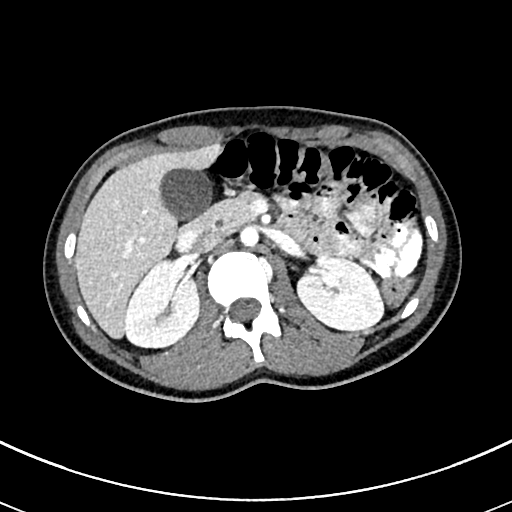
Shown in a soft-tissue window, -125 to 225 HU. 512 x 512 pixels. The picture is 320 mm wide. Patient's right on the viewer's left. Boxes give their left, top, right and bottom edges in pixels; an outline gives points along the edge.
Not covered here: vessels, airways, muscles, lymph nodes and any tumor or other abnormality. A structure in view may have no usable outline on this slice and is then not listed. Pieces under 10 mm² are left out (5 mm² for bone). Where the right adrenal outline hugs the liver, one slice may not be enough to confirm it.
CT, axial slice, 16-year-old girl, with contrast.
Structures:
- Vertebral canal: left=230, top=298, right=260, bottom=322
- Liver: outline (213, 144) (219, 144) (220, 149) (208, 166) (202, 169) (174, 167) (162, 175) (159, 196) (176, 221) (173, 243) (169, 252) (158, 259) (131, 290) (123, 316) (123, 335) (113, 338) (93, 317) (78, 281) (76, 248) (88, 206) (110, 176) (132, 163) (150, 156) (188, 152)
- Gallbladder: left=160, top=169, right=212, bottom=221
- Pancreas: outline (245, 191) (254, 191) (264, 197) (262, 199) (255, 199) (249, 203) (249, 208) (257, 215) (256, 219) (249, 223) (229, 229) (208, 233) (212, 221) (212, 218) (207, 211) (208, 209) (212, 205) (222, 200) (234, 199) (240, 193)
- Duodenum: left=175, top=214, right=210, bottom=253; outline (306, 227) (309, 229) (308, 233) (306, 237) (299, 243) (290, 235) (283, 231) (288, 228)
- Small bowel: outline (371, 155) (387, 163) (416, 191) (423, 245) (417, 266) (407, 275) (382, 278) (351, 255) (313, 255) (299, 245) (309, 235) (308, 226) (273, 227) (282, 212) (271, 197) (274, 191) (293, 182) (316, 187) (324, 181) (340, 181) (345, 169) (357, 156) (365, 159) with a hole (343, 204) (349, 209) (344, 213) (351, 225) (337, 214)
- Large bowel: outline (254, 132) (292, 139) (322, 150) (352, 146) (364, 150) (368, 155) (364, 158) (356, 155) (343, 170) (341, 179) (326, 179) (315, 186) (305, 181) (292, 181) (280, 187) (260, 189) (240, 179) (218, 177) (211, 166) (223, 145) (231, 139) (243, 138); left=380, top=275, right=415, bottom=309
- Right kidney: outline (166, 258) (170, 259) (170, 285) (169, 299) (162, 314) (165, 317) (173, 314) (172, 304) (178, 292) (186, 281) (192, 278) (199, 300) (198, 316) (188, 332) (171, 345) (161, 348) (141, 347) (133, 344) (126, 336) (126, 311) (135, 290) (146, 275) (159, 261)
- Left kidney: outline (324, 256) (350, 260) (369, 275) (379, 291) (384, 308) (381, 318) (375, 324) (356, 331) (340, 330) (321, 322) (306, 308) (297, 291) (297, 283) (303, 276) (315, 274) (321, 283) (329, 288) (338, 283) (338, 278) (332, 272) (316, 265) (316, 259)
- Bone: left=64, top=234, right=75, bottom=257; left=77, top=306, right=89, bottom=324; outline (228, 252) (249, 253) (256, 257) (263, 270) (271, 308) (277, 317) (280, 334) (278, 336) (267, 332) (261, 334) (259, 348) (263, 360) (259, 362) (254, 359) (253, 350) (245, 340) (227, 336) (223, 328) (228, 318) (232, 323) (239, 323) (247, 331) (251, 331) (252, 322) (261, 309) (260, 302) (254, 297) (239, 297) (225, 306) (217, 302) (209, 290) (209, 275) (212, 267); left=401, top=298, right=418, bottom=317; left=425, top=216, right=437, bottom=240
- Body surface (skin): outline (270, 105) (317, 108) (372, 118) (391, 126) (416, 148) (447, 194) (459, 229) (461, 269) (447, 310) (433, 330) (405, 357) (380, 371) (334, 387) (298, 389) (262, 383) (212, 401) (183, 402) (145, 395) (110, 381) (88, 365) (66, 341) (52, 316) (44, 289) (42, 265) (46, 237) (68, 184) (96, 150) (132, 128) (196, 110)